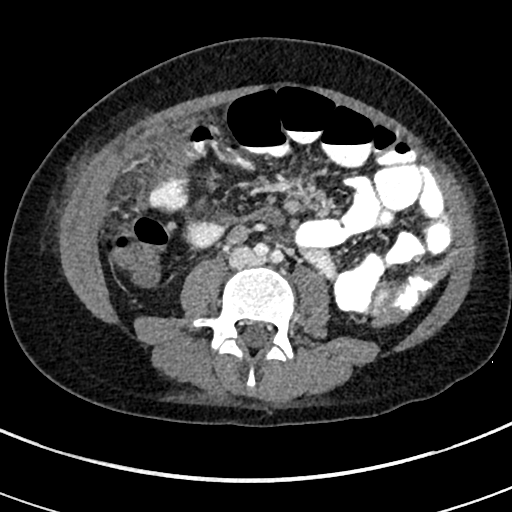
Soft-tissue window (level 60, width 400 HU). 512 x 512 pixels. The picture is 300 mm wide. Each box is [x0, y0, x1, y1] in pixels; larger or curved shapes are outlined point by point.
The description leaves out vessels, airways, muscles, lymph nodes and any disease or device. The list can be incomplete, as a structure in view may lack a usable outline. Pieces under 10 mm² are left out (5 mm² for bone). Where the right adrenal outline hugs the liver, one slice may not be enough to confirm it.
Axial CT image, 7-year-old boy, with contrast.
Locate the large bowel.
Outline 140,214 147,214 159,219 166,226 171,237 160,257 161,280 156,286 148,289 140,288 129,281 114,266 109,251 110,240 118,228 127,220; outline 386,312 397,313 401,315 403,318 401,321 383,329 373,329 371,327 372,320.
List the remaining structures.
- Small bowel: outline 288,84 322,93 390,128 416,150 433,174 451,220 453,254 444,277 407,315 385,310 363,317 342,311 328,278 312,266 294,244 294,231 300,223 337,218 349,211 354,189 344,180 348,176 373,175 376,165 371,154 357,167 344,167 326,154 317,138 308,144 290,140 292,153 274,159 254,159 257,166 250,172 208,155 201,157 191,169 190,183 214,212 225,216 243,215 270,202 285,213 284,220 279,223 250,221 233,225 213,243 202,248 192,247 185,241 184,223 178,215 149,209 143,203 139,194 141,174 169,133 192,119 212,116 241,94 with a hole 416,200 427,219 423,238 401,230 383,256 370,250 354,268 337,270 329,250 332,246 356,233 391,226 395,212 411,206
- Bone: outline 251,268 266,268 277,273 291,290 293,310 287,329 292,353 290,358 267,358 275,346 286,354 273,341 278,327 270,321 249,318 235,321 237,335 226,339 235,342 242,354 240,357 227,352 220,353 218,348 212,347 214,329 211,326 194,325 194,321 198,319 218,318 222,312 222,299 227,283 238,272; [247, 370, 254, 386]
- Body surface (skin): outline 261,36 324,42 371,56 406,77 444,114 483,171 510,239 510,325 493,354 475,372 433,397 372,419 286,427 172,423 118,413 69,393 39,371 26,356 14,335 1,295 1,265 12,222 28,182 76,119 125,81 165,60 202,46